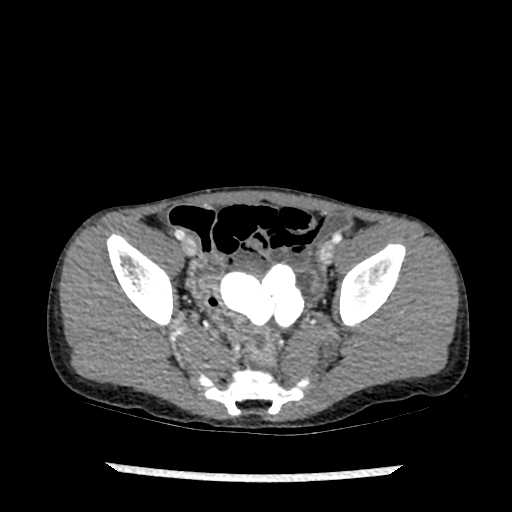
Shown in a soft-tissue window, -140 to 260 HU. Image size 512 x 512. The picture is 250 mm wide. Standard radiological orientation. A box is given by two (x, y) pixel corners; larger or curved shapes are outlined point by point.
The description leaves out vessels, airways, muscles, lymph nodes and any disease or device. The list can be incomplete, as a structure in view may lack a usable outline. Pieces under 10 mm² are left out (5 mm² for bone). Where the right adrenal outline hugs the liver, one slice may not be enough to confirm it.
Transverse CT slice, 6 y, boy, with intravenous contrast.
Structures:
The small intestine is at outline (235, 202) (291, 204) (318, 215) (345, 212) (353, 219) (350, 229) (334, 233) (320, 248) (319, 259) (326, 271) (322, 297) (308, 303) (287, 327) (279, 328) (271, 323) (253, 324) (246, 315) (224, 301) (220, 282) (225, 262) (215, 248) (212, 230) (218, 221) (219, 209); 29.0 cm². Large intestine: outline (186, 202) (204, 204) (215, 209) (216, 220) (210, 231) (211, 242) (223, 262) (218, 288) (224, 305) (248, 320) (241, 343) (227, 335) (208, 318) (204, 307) (188, 289) (186, 281) (188, 264) (198, 253) (196, 238) (189, 231) (174, 227) (166, 221) (166, 213) (171, 206); 10.1 cm². Rectum: (243, 326)-(274, 367); 2.7 cm². Bones at outline (112, 234) (122, 237) (163, 270) (168, 277) (172, 289) (172, 313) (166, 324) (159, 324) (149, 318) (122, 289) (112, 267) (107, 247) (107, 241); outline (246, 370) (268, 374) (272, 382) (286, 391) (296, 387) (302, 380) (307, 380) (308, 382) (300, 388) (303, 394) (301, 398) (283, 403) (277, 413) (274, 414) (268, 412) (272, 405) (270, 399) (257, 397) (236, 400) (234, 402) (235, 406) (240, 411) (238, 414) (232, 415) (223, 403) (206, 397) (205, 392) (210, 387) (200, 382) (202, 375) (210, 380) (213, 387) (220, 391) (225, 391) (235, 380) (234, 374) (238, 371) (242, 372); outline (388, 244) (400, 244) (405, 249) (392, 290) (386, 300) (372, 314) (356, 324) (345, 324) (339, 312) (343, 279) (355, 266). Skin surface: outline (246, 186) (296, 190) (398, 212) (416, 218) (434, 230) (455, 258) (467, 298) (469, 353) (464, 373) (456, 385) (440, 395) (385, 403) (335, 423) (299, 429) (232, 429) (170, 421) (100, 403) (71, 390) (52, 363) (47, 340) (47, 307) (54, 269) (74, 232) (91, 216) (108, 208) (175, 200) (215, 188).